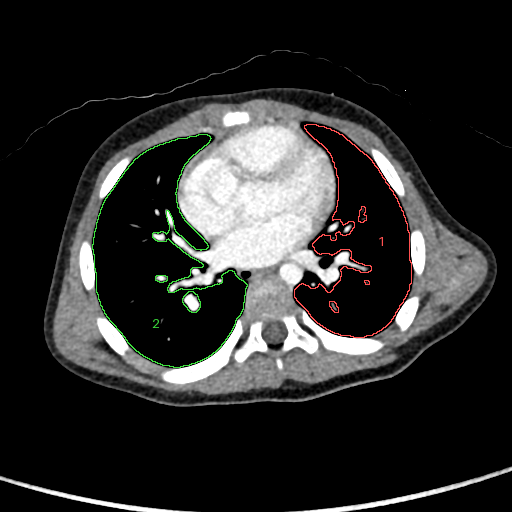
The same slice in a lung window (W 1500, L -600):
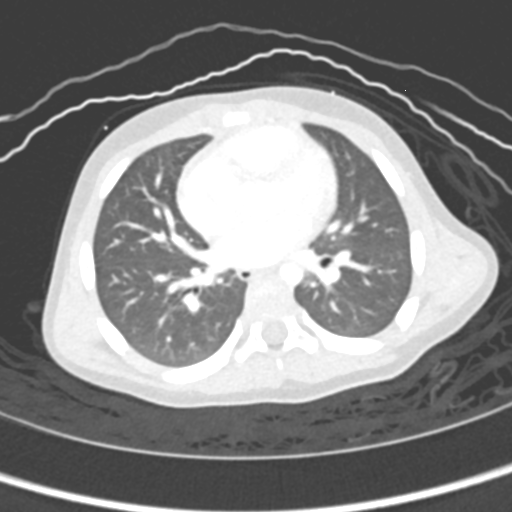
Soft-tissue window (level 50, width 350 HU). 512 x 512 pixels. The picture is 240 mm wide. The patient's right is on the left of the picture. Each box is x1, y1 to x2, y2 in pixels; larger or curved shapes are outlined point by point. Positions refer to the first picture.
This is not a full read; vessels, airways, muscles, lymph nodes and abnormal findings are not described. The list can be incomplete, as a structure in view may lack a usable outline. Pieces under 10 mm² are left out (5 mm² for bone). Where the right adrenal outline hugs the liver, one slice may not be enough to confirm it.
CT, axial slice, boy aged 2, contrast given.
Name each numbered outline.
1: left lung
2: right lung
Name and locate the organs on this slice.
Spinal canal: outline [274, 320, 282, 322, 285, 325, 287, 331, 285, 339, 280, 343, 276, 344, 267, 342, 263, 337, 264, 328, 269, 322]
Right lung: outline [198, 134, 207, 134, 211, 138, 184, 165, 175, 193, 182, 216, 208, 247, 200, 250, 191, 246, 175, 231, 172, 218, 166, 211, 168, 232, 154, 232, 152, 236, 158, 241, 168, 238, 203, 264, 202, 267, 193, 267, 188, 277, 173, 281, 167, 289, 173, 292, 180, 288, 200, 289, 218, 284, 222, 281, 221, 275, 228, 270, 234, 271, 247, 286, 243, 309, 221, 346, 200, 361, 173, 367, 152, 361, 136, 351, 104, 313, 96, 292, 92, 244, 102, 204, 133, 160, 154, 146] with a hole [189, 291, 196, 294, 200, 302, 195, 312, 182, 301]; 44.9 cm²
Left lung: outline [306, 124, 330, 128, 366, 154, 393, 191, 407, 223, 411, 262, 409, 290, 391, 321, 372, 335, 353, 337, 334, 333, 317, 323, 294, 297, 294, 289, 301, 283, 311, 288, 319, 283, 329, 292, 340, 279, 343, 266, 361, 272, 371, 269, 369, 265, 351, 259, 348, 249, 331, 255, 319, 254, 312, 246, 322, 234, 330, 235, 332, 240, 338, 231, 348, 234, 354, 223, 349, 221, 343, 225, 339, 219, 332, 220, 338, 199, 336, 169, 327, 150, 306, 131]; 29.6 cm²
Heart: outline [263, 125, 291, 128, 323, 150, 333, 171, 334, 202, 322, 227, 298, 250, 275, 263, 243, 266, 227, 259, 188, 220, 180, 200, 189, 174, 209, 153, 232, 135]; 35.6 cm²
Esophagus: x1=237 y1=268 x2=256 y2=279
Bones: outline [85, 242, 88, 244, 91, 250, 94, 272, 93, 285, 89, 289, 84, 285, 81, 278, 79, 266, 80, 250]; outline [99, 318, 105, 319, 109, 322, 125, 341, 127, 348, 122, 354, 117, 352, 102, 335, 97, 324, 97, 320]; x1=100 y1=159 x2=128 y2=197; outline [238, 321, 241, 323, 242, 331, 230, 352, 227, 362, 219, 369, 201, 379, 186, 383, 170, 382, 164, 378, 163, 375, 166, 372, 192, 366, 206, 360, 215, 354, 229, 338]; x1=224 y1=112 x2=249 y2=125; outline [256, 323, 261, 324, 260, 334, 261, 338, 266, 344, 266, 349, 264, 351, 254, 350, 242, 361, 239, 362, 235, 358, 235, 355, 239, 350, 244, 347, 248, 341, 250, 336, 250, 329, 252, 325]; outline [285, 317, 293, 317, 299, 327, 316, 340, 317, 348, 315, 351, 310, 353, 299, 346, 294, 346, 286, 350, 284, 349, 284, 341, 288, 336, 288, 329, 283, 319]; outline [304, 312, 316, 325, 331, 334, 346, 338, 362, 338, 375, 340, 379, 342, 381, 346, 375, 351, 365, 354, 349, 354, 328, 349, 324, 345, 320, 337, 304, 322]; outline [373, 150, 376, 150, 382, 154, 392, 165, 402, 183, 402, 195, 400, 195, 387, 180, 374, 158, 372, 153]; outline [413, 297, 417, 298, 417, 309, 411, 323, 403, 330, 396, 321, 396, 317, 404, 303]; outline [415, 231, 418, 231, 421, 234, 425, 248, 424, 266, 420, 273, 418, 273, 415, 270, 412, 263, 411, 255, 411, 236]
Skin surface: outline [258, 88, 305, 88, 326, 92, 354, 102, 382, 120, 405, 145, 450, 214, 489, 247, 495, 260, 495, 277, 487, 296, 454, 331, 398, 373, 305, 401, 268, 400, 182, 407, 105, 387, 73, 373, 48, 347, 44, 335, 44, 312, 62, 232, 86, 164, 115, 130, 159, 104, 188, 96]